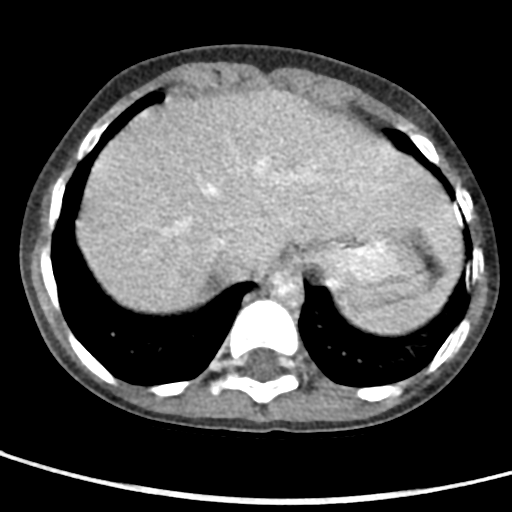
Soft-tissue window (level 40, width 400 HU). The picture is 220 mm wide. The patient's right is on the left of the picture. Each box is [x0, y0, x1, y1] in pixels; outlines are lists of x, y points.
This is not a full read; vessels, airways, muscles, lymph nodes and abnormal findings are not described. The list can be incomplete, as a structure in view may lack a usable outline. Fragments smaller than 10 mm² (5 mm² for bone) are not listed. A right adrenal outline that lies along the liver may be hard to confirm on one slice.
Axial CT, 6 y, female, with contrast.
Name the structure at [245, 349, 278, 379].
Spinal canal.
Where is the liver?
Outline 256,90 280,90 320,104 381,138 424,168 443,191 459,227 462,255 457,277 444,271 419,234 372,230 308,244 287,241 273,260 257,266 221,255 211,266 199,296 183,307 141,311 113,297 93,270 78,237 78,218 87,181 102,151 131,120 152,107 188,98.
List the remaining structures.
- Right lung: outline 149,97 155,100 134,113 98,149 85,177 73,218 71,242 85,284 108,335 129,354 134,355 151,346 158,356 217,298 239,284 247,287 225,336 209,362 194,377 163,383 132,383 107,368 68,324 52,264 52,242 66,188 79,164 118,117
- Left lung: outline 460,295 461,307 457,318 429,360 414,373 402,379 387,383 376,385 347,385 335,381 322,370 312,357 300,332 300,320 304,317 318,345 327,355 341,366 359,376 395,374 416,364 428,354 439,332 450,317 454,304; outline 393,132 401,133 405,136 418,150 423,159 422,160 418,158 413,153 399,145 392,135
- Spleen: outline 446,275 451,275 453,279 440,306 421,324 400,333 377,332 355,324 340,309 336,300 336,295 341,295 367,304 388,304 417,294
- Stomach: outline 378,232 402,236 416,246 431,279 426,287 394,301 364,301 336,291 312,265 299,262 296,258 301,250 310,246
- Bones: [41, 249, 57, 307]; [49, 179, 63, 226]; outline 70,335 107,371 113,379 112,383 101,378 82,362 72,347 69,338; outline 106,123 107,124 105,128 99,134 97,140 92,147 89,150 84,150 79,158 78,154 80,147 89,132 95,128 101,127; [152, 382, 187, 395]; outline 286,375 292,375 297,381 297,386 291,390 277,394 266,402 258,402 249,394 240,389 221,387 217,393 215,394 212,392 212,387 214,385 219,382 225,381 229,376 236,376 239,378 247,377 252,380 265,383 267,381 276,380; outline 259,300 274,301 285,309 295,328 297,347 289,355 270,347 253,347 241,354 235,360 240,362 235,363 230,348 232,329 241,312 247,306; [358, 386, 399, 401]; [411, 135, 438, 162]; outline 464,321 468,324 468,330 461,344 447,358 431,371 430,367 438,351 449,336 453,334; [456, 189, 471, 220]; [473, 249, 483, 278]
- Skin surface: outline 216,44 288,46 323,54 375,73 405,89 424,104 469,164 493,221 499,258 497,300 485,332 462,368 441,390 411,411 369,427 323,433 248,433 175,425 136,415 99,397 65,370 44,341 28,303 19,263 24,211 44,164 90,100 118,73 161,54